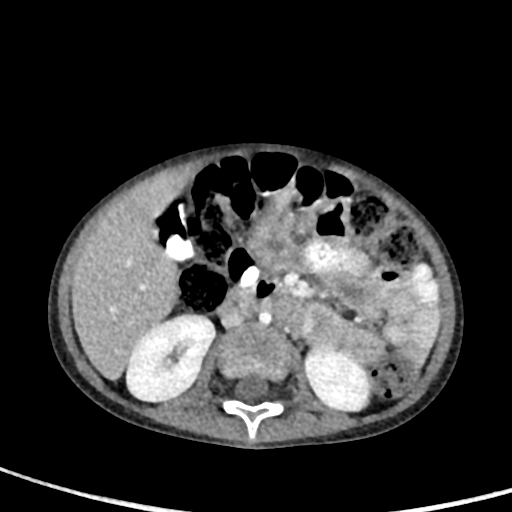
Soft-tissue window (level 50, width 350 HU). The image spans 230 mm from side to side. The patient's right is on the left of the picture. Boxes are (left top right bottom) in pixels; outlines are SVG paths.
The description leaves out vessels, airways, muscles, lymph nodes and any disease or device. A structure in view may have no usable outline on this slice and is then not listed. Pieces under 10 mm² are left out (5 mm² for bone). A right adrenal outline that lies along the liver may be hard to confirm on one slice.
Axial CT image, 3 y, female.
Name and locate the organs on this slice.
Liver at outline M186 169L191 170L187 180L154 213L147 225L151 244L177 268L173 279V304L136 337L122 374L111 380L91 362L76 332L71 303L75 262L96 225L117 201L148 182Z. Right kidney at outline M183 314L205 316L215 329V336L202 358L195 381L183 393L164 402H146L136 398L126 386V371L132 347L152 326Z. Small bowel at outline M182 189L184 190L185 232L193 248V253L183 262L176 263L154 244L150 238L149 229L150 223L157 212Z; outline M256 149L292 151L347 175L358 185L345 200L343 224L346 231L383 266L408 269L420 262L430 266L440 291L441 313L433 343L421 367L396 346L381 347L362 363L344 351L311 347L298 338L294 329L306 305L316 301L323 302L356 324L363 322L358 311L338 301L312 274L289 271L281 277L262 276L243 287L230 284L226 267L228 256L253 227L267 203L254 181L250 166V155Z. Large bowel: outline M232 152L247 157L251 178L265 203L247 232L226 256L228 290L218 311L205 315L181 310L176 300V277L196 251L186 223L188 182L205 163Z; outline M358 188H370L380 193L416 230L424 248L414 265L392 267L379 262L349 232L345 223L346 203Z; outline M388 347L403 351L414 362L419 372L412 389L404 396L393 400H384L375 393L370 384L367 371V364L370 357L376 352Z. Duodenum: outline M262 278H274L280 281L291 295L302 301L303 310L295 325L286 326L281 324L268 309L261 310L249 317L235 313H221L233 288H247Z. The vertebral canal is at outline M251 373H255L262 376L267 382V396L264 400L256 403L244 402L240 400L235 393L236 386L239 380L246 374Z. Left kidney at outline M316 348L347 354L360 364L370 392V399L365 407L353 412L343 411L325 404L317 396L304 368L306 354Z. Bone at outline M233 400L249 406H256L265 402L274 403L281 406V411L275 415L267 416L261 419L254 433L251 434L242 417L237 414L230 413L225 409L224 405L226 402Z. Body surface (skin): outline M235 143L310 148L351 162L401 192L441 236L461 287V345L453 370L442 389L409 420L383 433L352 441L273 449L231 448L175 437L127 422L91 400L61 366L49 333L48 295L56 260L76 223L105 194L144 168L188 150Z.